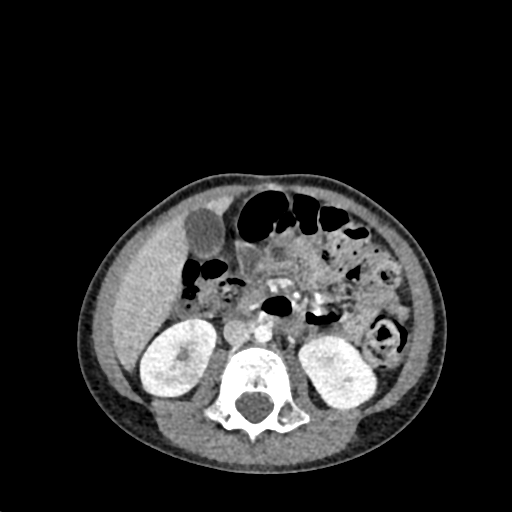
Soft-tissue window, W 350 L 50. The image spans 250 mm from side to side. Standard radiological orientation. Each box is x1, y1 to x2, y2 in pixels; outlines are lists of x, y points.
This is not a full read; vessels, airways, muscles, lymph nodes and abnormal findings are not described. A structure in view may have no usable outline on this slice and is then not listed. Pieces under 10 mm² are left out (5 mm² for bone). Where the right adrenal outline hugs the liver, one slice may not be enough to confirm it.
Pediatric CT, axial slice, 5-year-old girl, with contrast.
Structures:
Liver: outline [180, 215, 186, 254, 180, 265, 177, 290, 165, 317, 142, 348, 129, 373, 120, 364, 113, 343, 112, 313, 116, 297, 130, 264, 140, 250, 157, 230]; x1=207 y1=196 x2=232 y2=212
Gallbladder: x1=183 y1=207 x2=224 y2=257
Small intestine: outline [268, 188, 315, 196, 319, 200, 316, 221, 322, 238, 315, 257, 320, 266, 340, 280, 348, 293, 360, 286, 392, 290, 399, 302, 408, 308, 407, 317, 401, 318, 388, 305, 381, 306, 365, 324, 361, 339, 356, 344, 333, 334, 298, 339, 282, 332, 256, 304, 248, 307, 248, 313, 242, 312, 238, 304, 249, 282, 240, 270, 229, 237, 229, 225, 245, 200]
Large intestine: outline [215, 257, 224, 258, 230, 270, 242, 276, 247, 282, 246, 287, 232, 306, 225, 313, 214, 317, 169, 319, 168, 316, 180, 288, 181, 268, 184, 261, 188, 258, 206, 260]; outline [323, 204, 345, 209, 355, 223, 368, 227, 371, 241, 381, 245, 399, 264, 401, 280, 396, 288, 374, 284, 362, 285, 337, 277, 320, 263, 317, 255, 324, 243, 324, 237, 318, 218]; x1=362 y1=307 x2=409 y2=369
Right kidney: outline [189, 319, 204, 320, 211, 324, 215, 332, 215, 343, 201, 376, 192, 387, 178, 395, 162, 396, 150, 393, 144, 387, 140, 376, 140, 364, 145, 351, 166, 329]
Left kidney: outline [320, 336, 334, 336, 348, 342, 372, 371, 375, 390, 360, 404, 349, 408, 331, 406, 324, 400, 306, 373, 299, 359, 300, 349, 306, 342]
Bones: outline [250, 348, 268, 350, 280, 358, 288, 378, 290, 403, 307, 415, 308, 421, 283, 432, 266, 428, 252, 438, 243, 428, 227, 429, 217, 419, 204, 415, 204, 410, 220, 395, 222, 376, 231, 357] with a hole [246, 390, 264, 391, 274, 403, 272, 412, 258, 424, 247, 421, 234, 406, 235, 399]
Skin surface: outline [223, 173, 266, 176, 312, 174, 347, 184, 395, 217, 413, 236, 429, 261, 439, 284, 446, 316, 441, 371, 418, 414, 396, 435, 371, 451, 328, 467, 293, 473, 239, 473, 214, 469, 178, 459, 137, 440, 108, 417, 89, 391, 78, 359, 78, 320, 84, 296, 100, 263, 120, 236, 167, 196, 191, 182]